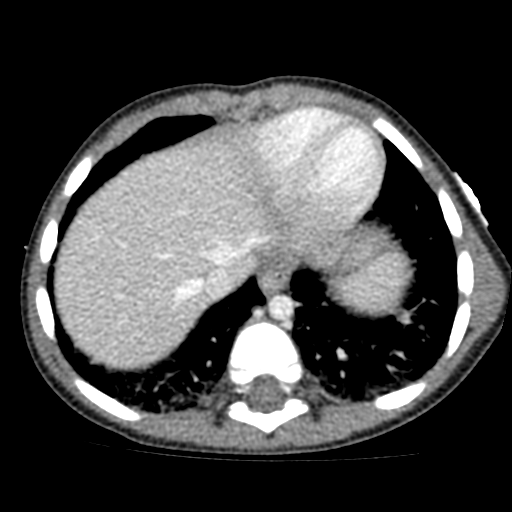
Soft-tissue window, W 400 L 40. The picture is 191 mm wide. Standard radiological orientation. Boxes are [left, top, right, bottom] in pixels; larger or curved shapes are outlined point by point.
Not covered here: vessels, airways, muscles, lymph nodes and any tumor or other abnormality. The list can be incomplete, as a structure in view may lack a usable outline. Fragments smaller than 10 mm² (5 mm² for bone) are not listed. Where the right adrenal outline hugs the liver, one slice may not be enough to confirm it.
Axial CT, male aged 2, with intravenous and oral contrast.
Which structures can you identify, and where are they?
| Label | Position |
|---|---|
| Spinal canal | [247, 374, 284, 411] |
| Right lung | outline 63,337 67,339 71,347 69,355 73,357 78,356 85,364 85,369 78,369 65,353 62,346; outline 185,116 204,116 211,122 194,133 149,151 141,152 123,164 90,192 73,208 72,214 68,216 69,206 74,195 91,171 106,155 119,148 145,126 159,118; outline 250,281 254,282 255,286 262,296 262,300 260,302 256,301 252,303 247,310 246,316 239,323 227,326 214,324 205,328 201,326 202,320 215,306 238,292 |
| Left lung | outline 303,273 308,274 321,291 321,299 316,306 318,309 361,324 360,327 350,325 335,329 333,334 325,340 330,346 330,350 327,353 317,351 309,357 305,356 302,346 296,337 296,333 299,330 302,328 308,330 310,327 300,319 299,312 304,307 304,303 294,296 296,291 292,286 295,276; outline 387,141 406,158 433,193 455,257 453,319 441,352 428,366 407,355 402,344 388,337 396,332 396,326 400,333 410,328 424,330 419,310 424,304 436,302 425,295 426,289 419,281 418,259 412,255 393,224 376,211 386,177 388,157 384,144 |
| Heart | outline 317,105 350,114 372,128 383,147 385,168 375,197 361,218 324,249 303,256 292,248 280,217 250,174 242,157 241,138 248,126 263,118 285,110 |
| Esophagus | [258, 258, 291, 293] |
| Liver | outline 218,136 228,136 236,141 241,160 255,187 276,214 292,253 264,256 247,277 205,307 177,345 158,361 135,368 111,367 96,361 72,339 57,306 56,265 66,233 87,201 126,167 156,152; outline 353,228 355,231 336,262 322,268 315,269 305,261 305,258 312,257 323,251 |
| Spleen | outline 386,252 403,252 411,267 411,278 406,291 391,311 380,315 362,313 342,305 332,296 328,289 329,280 351,275 |
| Stomach | outline 360,226 372,227 379,230 386,237 388,246 381,253 354,271 345,274 338,274 336,273 336,268 |
| Bones | [36, 288, 53, 337]; [40, 220, 57, 262]; [64, 158, 90, 195]; outline 76,380 80,380 88,384 133,411 139,417 134,420 129,420 123,419 110,413 94,403 83,394 77,386 75,382; outline 290,399 299,400 307,407 307,409 304,412 281,423 268,432 254,425 234,419 229,414 231,409 230,407 237,402 244,403 251,412 268,414 274,411 281,410 286,402; outline 262,322 276,326 291,342 297,356 296,363 300,367 300,376 296,380 285,382 271,373 258,374 243,384 232,379 231,371 237,369 232,366 230,361 239,335 249,326; outline 379,118 391,125 408,142 420,159 420,167 414,164 394,143 374,126 374,122; [376, 383, 424, 409]; [439, 190, 461, 236]; [448, 302, 470, 355]; [457, 251, 473, 295] |
| Skin surface | outline 275,76 315,76 343,82 376,96 397,111 469,187 495,239 510,256 506,303 510,302 510,307 489,348 448,395 415,419 362,443 319,453 234,456 160,449 121,437 96,425 63,401 44,379 32,358 22,325 20,285 24,255 34,224 51,189 81,145 103,121 122,107 148,94 175,86 243,83 |